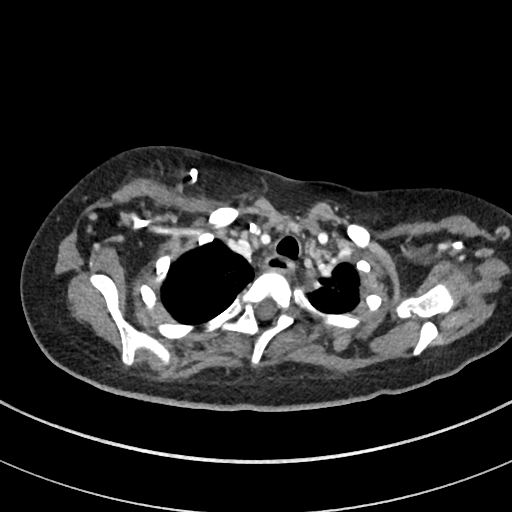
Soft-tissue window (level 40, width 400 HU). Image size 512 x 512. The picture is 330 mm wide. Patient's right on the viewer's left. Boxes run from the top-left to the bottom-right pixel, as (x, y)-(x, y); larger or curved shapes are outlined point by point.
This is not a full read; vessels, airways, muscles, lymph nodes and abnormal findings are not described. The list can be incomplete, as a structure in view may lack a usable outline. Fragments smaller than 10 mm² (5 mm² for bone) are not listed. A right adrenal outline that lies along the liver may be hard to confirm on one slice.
Axial CT image, male, 13 years old, with contrast.
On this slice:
[{"structure": "right lung", "location": ["outline (215, 240) (242, 257) (252, 269) (253, 277) (213, 317) (199, 323) (183, 323) (166, 308) (162, 301) (162, 288) (174, 263) (188, 252)"]},
{"structure": "spinal canal", "location": ["(256, 299)-(276, 319)"]},
{"structure": "esophagus", "location": ["(264, 256)-(294, 272)"]},
{"structure": "left lung", "location": ["(309, 263)-(359, 313)"]},
{"structure": "bones", "location": ["outline (94, 275) (104, 275) (113, 282) (117, 291) (117, 308) (122, 319) (137, 332) (145, 334) (160, 344) (169, 355) (167, 361) (145, 346) (139, 346) (134, 350) (133, 360) (130, 363) (124, 361) (120, 330) (108, 309) (103, 294) (91, 282) (91, 277)", "(140, 285)-(155, 307)", "(156, 256)-(169, 280)", "(159, 324)-(191, 338)", "(198, 233)-(213, 244)", "(209, 208)-(237, 227)", "outline (236, 299) (239, 304) (238, 311) (219, 326) (210, 329) (209, 323) (226, 310)", "outline (248, 305) (252, 309) (253, 316) (257, 326) (257, 330) (255, 332) (249, 333) (243, 331) (236, 331) (227, 329) (223, 326) (225, 324) (235, 324) (245, 313) (246, 306)", "(243, 273)-(290, 307)", "outline (283, 315) (290, 317) (292, 319) (292, 322) (275, 333) (268, 340) (261, 352) (259, 359) (257, 362) (254, 362) (252, 360) (252, 357) (254, 354) (254, 349) (260, 337) (268, 330) (274, 328) (277, 325) (279, 318)", "(294, 290)-(315, 311)", "(327, 315)-(358, 328)", "(347, 225)-(369, 246)", "(357, 260)-(370, 272)", "(366, 295)-(380, 310)", "outline (438, 285) (442, 285) (447, 290) (452, 300) (452, 304) (447, 311) (441, 311) (430, 316) (421, 316) (411, 309) (409, 311) (410, 314) (407, 317) (401, 317) (398, 314) (397, 309) (404, 301) (411, 298) (418, 298)", "outline (427, 322) (430, 322) (435, 326) (437, 330) (437, 335) (420, 352) (415, 354) (414, 350) (419, 341) (421, 329)"]},
{"structure": "skin surface", "location": ["outline (154, 145) (192, 148) (290, 178) (326, 181) (358, 189) (451, 188) (473, 194) (509, 211) (510, 340) (457, 373) (418, 389) (360, 403) (305, 411) (225, 412) (156, 405) (119, 397) (74, 378) (44, 354) (26, 321) (20, 295) (20, 276) (26, 252) (51, 210) (90, 171) (116, 154)"]}]